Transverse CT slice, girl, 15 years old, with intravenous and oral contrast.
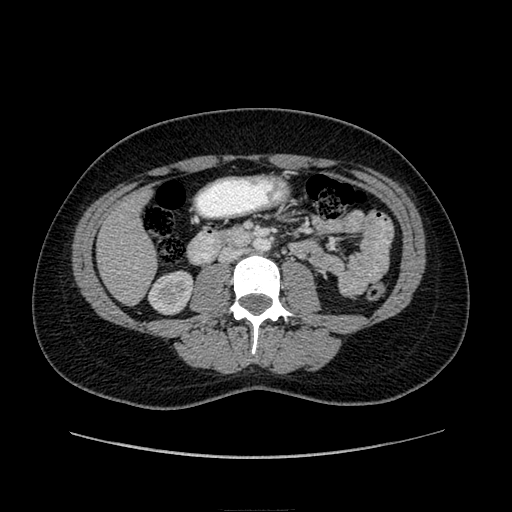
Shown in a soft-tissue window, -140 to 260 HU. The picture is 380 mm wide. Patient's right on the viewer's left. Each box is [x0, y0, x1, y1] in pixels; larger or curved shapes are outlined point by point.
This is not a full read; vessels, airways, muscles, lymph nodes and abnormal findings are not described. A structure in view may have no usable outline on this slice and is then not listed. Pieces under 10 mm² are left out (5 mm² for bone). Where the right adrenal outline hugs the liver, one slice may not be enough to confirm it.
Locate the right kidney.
At [148, 271, 193, 314]; 8.2 cm².
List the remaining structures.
- Liver: outline 144,189 149,189 152,193 140,211 139,218 155,250 157,268 141,300 135,305 126,305 114,297 102,280 96,257 97,239 110,212 126,198; 27.1 cm²
- Large intestine: outline 171,178 181,180 187,187 187,202 176,215 176,225 185,244 186,251 185,256 180,261 164,263 160,258 152,236 144,224 143,215 156,188 165,180; [304, 172, 368, 218]; [367, 281, 385, 301]; 26.8 cm²
- Duodenum: outline 235,225 243,226 249,231 250,241 247,246 224,247 207,265 200,266 190,261 188,257 189,247 199,232 205,229 222,230; 8.6 cm²
- Stomach: outline 264,174 279,175 289,181 291,191 281,205 262,211 212,220 200,216 195,211 193,204 195,195 211,182 230,176; 18.7 cm²
- Small intestine: outline 353,209 364,213 369,210 387,213 393,221 394,231 386,273 370,282 361,295 345,297 340,293 339,280 334,273 296,257 288,245 307,238 314,231 309,216 295,219 294,214 307,212 320,220 338,221; 32.5 cm²
- Bones: outline 254,255 265,258 276,266 279,274 278,301 290,314 285,316 279,315 275,320 267,317 260,323 255,352 252,353 253,324 246,317 236,319 231,307 236,302 255,316 263,313 273,303 272,299 263,293 253,292 237,297 234,291 233,277 236,266 242,260
- Skin surface: outline 234,108 285,108 349,122 394,147 429,185 447,214 461,249 469,288 469,311 457,352 427,383 393,401 371,405 334,405 255,389 182,409 149,411 95,397 71,384 48,362 34,330 34,276 50,225 76,182 102,153 142,128 181,116